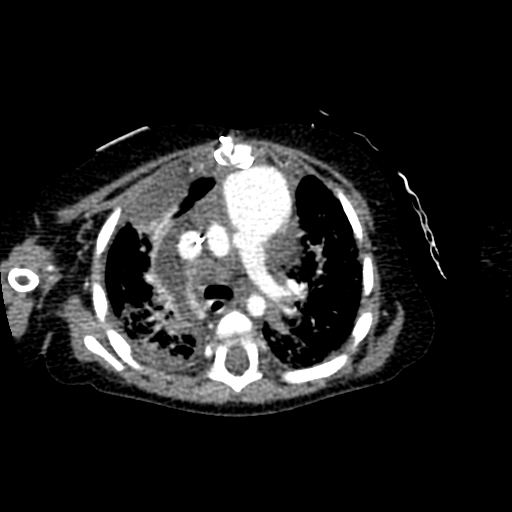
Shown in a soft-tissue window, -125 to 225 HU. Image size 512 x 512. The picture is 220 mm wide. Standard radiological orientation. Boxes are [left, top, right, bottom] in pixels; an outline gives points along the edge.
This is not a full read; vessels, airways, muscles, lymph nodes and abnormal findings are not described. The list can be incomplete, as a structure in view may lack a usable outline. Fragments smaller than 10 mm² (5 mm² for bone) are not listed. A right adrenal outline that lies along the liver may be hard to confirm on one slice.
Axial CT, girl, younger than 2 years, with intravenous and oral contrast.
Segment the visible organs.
- Spinal canal: [225, 348, 248, 372]
- Right lung: outline 126,222 132,223 149,238 150,265 146,277 154,294 152,317 157,327 169,334 189,333 196,339 195,349 187,358 173,355 154,343 131,340 110,309 104,286 105,257 115,233; outline 202,176 211,179 212,185 210,189 187,209 181,211 179,204 186,185 192,179
- Left lung: outline 313,179 330,190 347,218 361,268 361,287 359,305 345,340 319,361 307,363 297,360 284,349 281,338 288,332 290,323 302,315 307,302 308,284 298,276 306,247 305,231 297,213 296,192 301,184
- Esophagus: [205, 299, 233, 317]
- Skeleton: [8, 268, 38, 291]; outline 86,336 93,337 111,356 120,363 122,368 119,370 117,369 101,355 90,350 84,342 84,338; [93, 284, 106, 320]; [97, 209, 119, 253]; [107, 330, 138, 367]; outline 248,340 255,345 257,351 256,371 261,375 259,378 247,383 239,391 236,391 226,383 210,377 209,374 214,367 216,351 220,346 224,346 226,348 224,359 225,369 234,376 243,375 250,367 250,360 247,350 242,342; [218, 311, 250, 335]; [222, 144, 249, 162]; outline 344,355 346,358 343,364 333,373 327,376 301,382 292,382 285,377 289,372 312,368; outline 340,193 349,202 355,212 357,220 361,227 360,238 354,231 348,216 344,210 342,202 338,195; [353, 313, 371, 343]; [363, 257, 373, 293]
- Outer skin contour: outline 176,123 239,128 302,123 327,128 360,146 378,165 391,186 397,204 400,240 431,309 433,334 425,352 382,383 278,413 243,417 182,411 65,383 29,360 19,349 1,305 1,220 28,205 53,180 108,142 140,128; outline 498,217 510,218 510,225 503,224 495,230 491,238 489,255 491,269 494,275 501,281 510,282 510,289 506,291 495,289 486,281 480,267 479,260 480,243 484,231 489,223